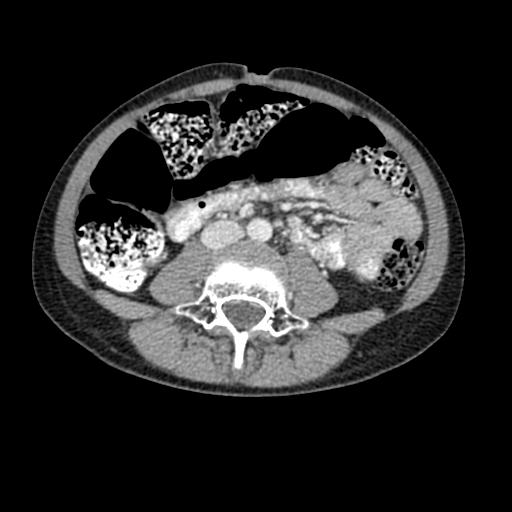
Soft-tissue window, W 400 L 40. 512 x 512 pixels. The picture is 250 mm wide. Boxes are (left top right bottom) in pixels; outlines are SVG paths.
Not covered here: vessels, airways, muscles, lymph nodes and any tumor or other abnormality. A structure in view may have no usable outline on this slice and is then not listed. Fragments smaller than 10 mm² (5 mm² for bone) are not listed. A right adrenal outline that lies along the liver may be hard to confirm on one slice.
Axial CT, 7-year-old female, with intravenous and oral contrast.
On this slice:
| Organ or tissue | Where |
|---|---|
| Large intestine | outline M231 85L261 86L320 100L368 119L388 137L411 170L428 226L423 258L406 286L382 289L377 281L392 242L396 239L414 240L419 236L420 211L416 205L399 197L369 164L361 160H350L322 171L282 179L239 178L198 195L172 199L162 216L168 253L131 292L115 289L84 269L75 243L78 212L90 175L111 143L133 122L159 105Z |
| Small intestine | outline M350 164L363 167L403 204L411 206L419 219V229L414 236H397L388 242L372 280L359 277L346 261L344 239L349 218L330 203L317 198L248 200L215 211L182 241L175 240L167 230L168 211L189 200L233 186L311 178Z |
| Bones | outline M223 262L237 264L248 271L258 268L269 272L284 289L287 309L292 315L299 314L307 320V325L302 330L292 328L274 336L268 330L255 328L266 313L259 303L247 299L225 301L221 305L224 315L238 334L244 332L247 335L242 362L238 367L234 362L235 336L227 326L219 325L207 329L192 317L179 315L181 306L192 305L200 298L207 279Z |
| Skin surface | outline M211 63L236 64L256 73L296 67L331 76L387 109L430 152L457 203L464 236L465 268L461 297L451 323L421 354L375 378L338 389L284 397L217 396L161 385L120 371L68 337L44 312L32 281L33 240L48 190L67 157L94 126L132 97L180 72Z |